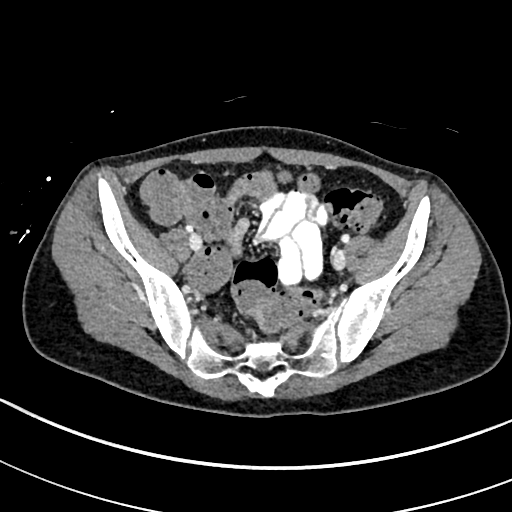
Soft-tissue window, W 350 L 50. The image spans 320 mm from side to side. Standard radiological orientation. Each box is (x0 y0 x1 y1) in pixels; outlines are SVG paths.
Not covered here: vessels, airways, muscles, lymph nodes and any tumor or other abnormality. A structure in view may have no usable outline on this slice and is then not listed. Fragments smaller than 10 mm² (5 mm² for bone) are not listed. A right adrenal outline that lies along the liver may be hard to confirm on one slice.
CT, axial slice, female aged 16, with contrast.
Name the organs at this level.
Small bowel and large bowel.
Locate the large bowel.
Outline M161 167L174 172L179 179V206L181 218L176 223L169 226L160 225L151 219L149 214L150 209L142 203L139 195V186L145 176Z; outline M210 244L225 245L235 265L243 258L270 255L277 264L281 286H315L323 289V296L302 321L273 333H264L250 316L237 309L228 279L211 294L197 290L184 279L183 269L187 260L198 249Z; outline M284 169L288 170L292 176H296L307 172H315L321 181V186L317 191H308L297 187L295 182L292 180L287 183L279 181L276 178V174L278 171Z; outline M344 186L365 188L376 193L383 200V209L367 233L339 229L332 222L329 210L323 202L322 196L332 188Z.
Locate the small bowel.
Outline M259 169L270 170L282 192L292 189L311 192L327 210V223L319 227L322 272L311 281L303 279L298 283H281L278 243L273 240L252 241L262 217L255 197L243 195L235 204V217L249 221L242 238L241 256L236 260L227 244L206 242L183 215L181 179L197 171L207 172L215 182V195L221 198L237 177Z.
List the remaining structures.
Bone: outline M100 178L110 187L123 226L135 250L147 263L168 276L183 296L190 320L183 358L168 345L156 325L141 276L116 249L106 232L98 190Z; outline M426 196L430 211L421 253L392 288L375 331L353 359L342 361L340 357L338 324L341 311L333 324L337 366L326 377L299 372L278 384L272 395L265 396L250 391L237 375L225 373L204 378L193 373L188 359L192 353L190 343L195 329L205 335L202 339L207 346L221 356L231 354L238 357L248 345L260 343H278L284 353L303 355L312 345L316 330L344 300L349 299L355 289L384 276L395 265L405 247L417 207Z with a hole M245 365L256 373L274 368L277 374L261 382L249 374L239 373Z
Body surface (skin): outline M240 126H287L318 132L387 160L426 170L440 178L487 241L510 297V346L497 363L484 375L464 385L389 407L325 417L294 414L247 419L150 401L43 357L32 346L24 328V282L38 243L78 174L101 158Z